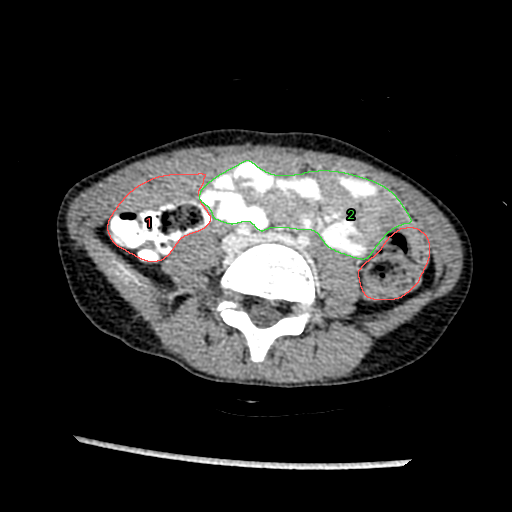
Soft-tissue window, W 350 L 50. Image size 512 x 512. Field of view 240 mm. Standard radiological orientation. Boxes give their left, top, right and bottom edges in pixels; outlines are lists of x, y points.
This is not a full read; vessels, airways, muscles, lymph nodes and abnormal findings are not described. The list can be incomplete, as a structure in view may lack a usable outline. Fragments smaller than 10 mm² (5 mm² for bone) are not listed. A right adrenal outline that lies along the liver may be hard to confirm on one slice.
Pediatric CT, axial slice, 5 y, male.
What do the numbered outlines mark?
1: large intestine
2: small intestine
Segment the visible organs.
- Small intestine: outline (245, 160) (275, 175) (329, 170) (372, 180) (396, 196) (411, 221) (389, 231) (371, 254) (361, 259) (331, 249) (310, 229) (270, 227) (261, 231) (249, 221) (231, 224) (215, 219) (199, 199) (201, 189) (219, 174)
- Large intestine: outline (198, 173) (205, 174) (198, 194) (210, 215) (210, 221) (204, 228) (182, 237) (167, 256) (157, 261) (141, 259) (112, 241) (107, 230) (108, 220) (118, 204) (135, 187) (158, 176); outline (406, 227) (419, 229) (426, 235) (429, 242) (429, 257) (418, 282) (398, 298) (367, 297) (360, 286) (358, 270) (381, 248) (389, 236) (400, 228)
- Bones: outline (223, 301) (229, 301) (235, 304) (235, 307) (232, 308) (233, 310) (242, 311) (247, 314) (250, 321) (257, 328) (261, 329) (271, 327) (284, 318) (297, 317) (306, 313) (308, 314) (308, 317) (300, 333) (296, 335) (285, 334) (278, 336) (267, 349) (263, 359) (261, 361) (254, 361) (251, 358) (250, 348) (243, 332) (238, 328) (227, 324) (223, 320) (220, 314) (221, 311) (217, 308); outline (266, 243) (279, 244) (291, 250) (309, 267) (314, 277) (314, 297) (310, 304) (280, 298) (269, 299) (242, 293) (222, 285) (221, 280) (226, 270) (239, 256)
- Skin surface: outline (216, 129) (307, 132) (342, 140) (403, 172) (452, 211) (469, 239) (471, 281) (454, 318) (425, 354) (391, 373) (354, 383) (310, 387) (244, 386) (205, 379) (171, 361) (139, 351) (105, 333) (86, 317) (72, 295) (58, 250) (57, 217) (68, 191) (83, 178) (120, 160) (178, 138)